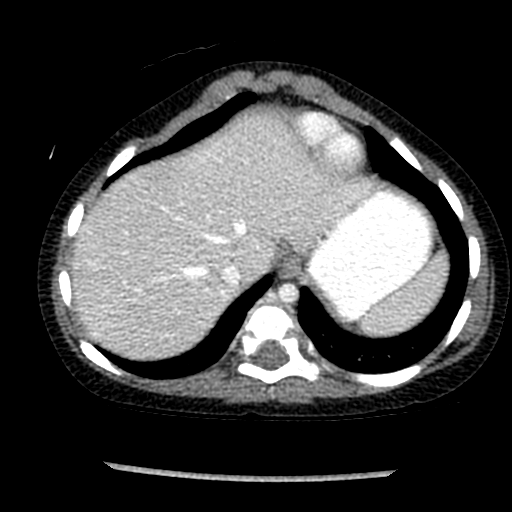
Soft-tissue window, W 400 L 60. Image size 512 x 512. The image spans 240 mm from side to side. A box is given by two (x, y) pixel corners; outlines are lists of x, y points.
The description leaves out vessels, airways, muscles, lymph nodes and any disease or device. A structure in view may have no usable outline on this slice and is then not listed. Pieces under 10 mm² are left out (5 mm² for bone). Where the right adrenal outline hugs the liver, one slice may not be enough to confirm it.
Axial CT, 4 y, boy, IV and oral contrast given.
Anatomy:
[{"structure": "liver", "location": ["outline (268, 107) (283, 107) (291, 112) (289, 126) (293, 135) (323, 171) (339, 179) (369, 176) (377, 183) (374, 191) (347, 211) (305, 255) (299, 256) (290, 251) (277, 255) (272, 266) (243, 286) (197, 341) (183, 351) (169, 357) (146, 359) (119, 353) (90, 340) (83, 332) (76, 313) (73, 259) (84, 222) (106, 190) (133, 170) (197, 146) (246, 111)"]},
{"structure": "right lung", "location": ["outline (266, 277) (269, 280) (268, 285) (247, 308) (237, 330) (222, 353) (214, 361) (199, 369) (172, 377) (142, 375) (131, 371) (121, 363) (121, 361) (124, 361) (128, 364) (156, 364) (189, 354) (207, 340) (230, 307)", "outline (241, 94) (251, 95) (252, 98) (244, 105) (237, 107) (232, 111) (215, 128) (181, 147) (154, 157) (148, 157) (145, 160) (139, 160) (165, 146) (180, 131) (193, 122) (215, 112) (233, 98)"]},
{"structure": "spinal canal", "location": ["(256, 342)-(285, 368)"]},
{"structure": "esophagus", "location": ["(275, 255)-(298, 278)"]},
{"structure": "heart", "location": ["outline (300, 111) (326, 111) (335, 113) (342, 118) (360, 135) (367, 154) (366, 165) (351, 176) (337, 176) (324, 168) (294, 130) (293, 116)"]},
{"structure": "left lung", "location": ["outline (368, 128) (381, 136) (440, 191) (465, 236) (468, 258) (461, 303) (441, 339) (416, 361) (397, 369) (375, 372) (343, 367) (319, 351) (298, 319) (302, 292) (308, 290) (331, 320) (345, 332) (366, 339) (394, 338) (419, 326) (437, 308) (450, 279) (451, 255) (428, 207) (374, 169) (365, 136)"]},
{"structure": "stomach", "location": ["outline (382, 190) (401, 194) (424, 211) (433, 233) (433, 249) (412, 276) (383, 295) (357, 319) (344, 321) (321, 287) (308, 275) (307, 263) (318, 244) (347, 215)"]},
{"structure": "spleen", "location": ["outline (444, 253) (448, 259) (448, 266) (443, 289) (434, 306) (422, 319) (402, 331) (385, 336) (373, 335) (362, 326) (360, 321) (367, 312) (415, 278) (431, 259)"]},
{"structure": "bones", "location": ["(58, 271)-(71, 305)", "(67, 204)-(83, 235)", "outline (83, 341) (90, 344) (96, 349) (119, 373) (118, 374) (110, 371) (98, 365) (87, 357) (80, 346)", "(107, 147)-(134, 175)", "outline (262, 306) (280, 308) (291, 319) (293, 327) (289, 327) (282, 338) (292, 337) (296, 339) (297, 350) (300, 355) (318, 368) (315, 379) (310, 380) (301, 375) (287, 375) (269, 383) (238, 370) (241, 364) (249, 363) (272, 371) (290, 360) (285, 347) (278, 340) (272, 338) (265, 339) (252, 353) (246, 354) (244, 352) (242, 337) (245, 335) (255, 336) (251, 330) (246, 330) (245, 326) (253, 312)", "(307, 342)-(317, 357)", "outline (413, 366) (419, 367) (417, 373) (407, 380) (392, 386) (370, 385) (368, 383) (360, 381) (357, 377) (358, 375) (379, 375) (393, 373)", "outline (395, 138) (397, 138) (408, 149) (416, 159) (420, 166) (420, 169) (415, 167) (406, 160) (390, 143)", "(439, 180)-(463, 218)", "(446, 300)-(470, 343)", "(469, 236)-(480, 277)"]},
{"structure": "skin surface", "location": ["outline (260, 60) (315, 66) (358, 86) (445, 150) (468, 174) (491, 209) (510, 248) (510, 301) (485, 361) (470, 378) (446, 395) (424, 403) (343, 420) (202, 417) (164, 413) (116, 403) (92, 393) (76, 380) (56, 351) (40, 310) (37, 267) (48, 221) (71, 179) (112, 134) (154, 104) (210, 71) (239, 62)"]}]